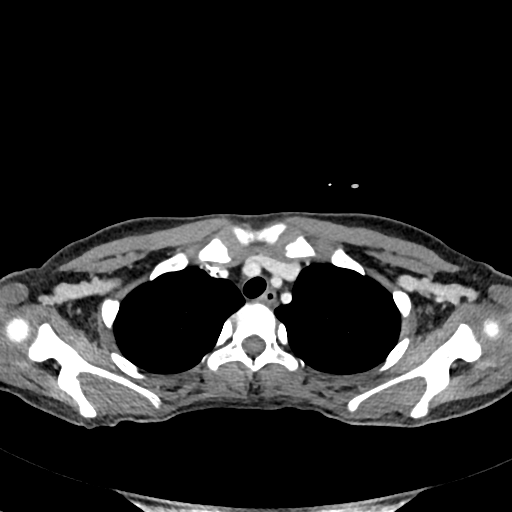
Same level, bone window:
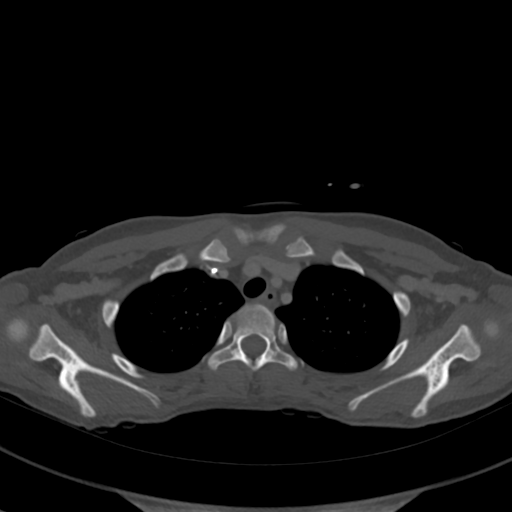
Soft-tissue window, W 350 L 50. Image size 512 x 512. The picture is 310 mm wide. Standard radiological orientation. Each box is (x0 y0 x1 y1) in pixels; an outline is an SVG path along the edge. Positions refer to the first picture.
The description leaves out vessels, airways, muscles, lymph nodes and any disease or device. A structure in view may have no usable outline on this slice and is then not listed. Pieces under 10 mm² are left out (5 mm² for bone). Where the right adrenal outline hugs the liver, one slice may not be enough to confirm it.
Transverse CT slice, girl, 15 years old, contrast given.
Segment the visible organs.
[{"structure": "spinal canal", "location": ["(243 337 264 355)"]},
{"structure": "right lung", "location": ["outline M188 268H197L210 278L228 281L242 296V303L225 318L212 347L195 364L173 372L148 370L132 362L116 340L114 323L120 305L139 286L169 272Z"]},
{"structure": "left lung", "location": ["outline M312 264H330L352 270L374 280L391 295L399 313V332L395 344L376 365L353 373L321 371L299 357L290 346L286 326L278 318V308L292 301V289L298 276Z"]},
{"structure": "thymus", "location": ["(248 245 271 256)"]},
{"structure": "esophagus", "location": ["(263 289 276 304)"]},
{"structure": "bones", "location": ["(7 319 27 341)", "outline M45 323L64 343L90 365L124 378L154 394L158 399L157 406L142 393L122 383L91 372L80 371L76 375V379L82 394L95 411L93 416L83 415L80 412L78 403L58 385L61 364L53 357L37 361L31 359L28 354L30 347L38 336L40 326Z", "(102 300 118 327)", "outline M113 353H116L130 362L142 377H133L124 372L112 359L111 355Z", "outline M178 254H183L187 260V263L184 267L181 269L165 271L152 279L150 278V275L159 264Z", "(199 238 229 262)", "outline M254 304H261L271 312L275 322V342L283 352L293 357L297 362V366L294 369H289L281 363L268 362L253 370L239 360H232L221 363L214 370L210 368L208 365L209 357L217 350L228 345L233 339L238 326L237 313L246 305Z with a hole M253 333L259 335L265 341L266 347L252 365L251 360L241 347V342L246 336Z", "(217 320 231 344)", "(234 228 253 243)", "outline M279 224L283 225L284 228L278 234L274 241L271 242L264 237H258V235L264 230Z", "(278 324 286 343)", "(286 237 314 257)", "(299 360 303 365)", "outline M337 250H341L349 258L356 262L363 269L364 272L361 273L355 269L334 264L332 262V256Z", "outline M461 324H465L471 330L481 352L473 361H466L460 357L452 361L448 369L449 380L447 385L431 397L424 415L418 417L411 415L412 410L426 391L427 382L423 376H415L393 383L363 399L355 409L351 410L349 408L348 404L355 397L420 366L455 333Z", "outline M406 338L408 340V344L401 357L393 365L385 369H382L391 351L402 340Z", "(393 291 410 316)", "(485 323 497 335)"]},
{"structure": "skin surface", "location": ["outline M271 211L357 212L384 216L415 226L463 254L510 274V395L466 415L415 427L353 425L292 408L217 407L157 422L85 428L65 423L1 392V276L37 266L70 243L133 218Z"]}]